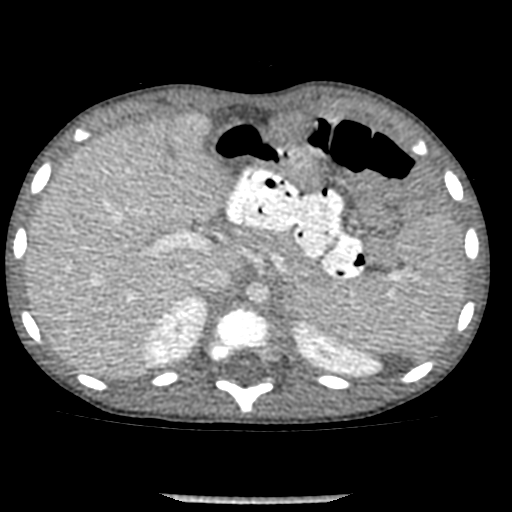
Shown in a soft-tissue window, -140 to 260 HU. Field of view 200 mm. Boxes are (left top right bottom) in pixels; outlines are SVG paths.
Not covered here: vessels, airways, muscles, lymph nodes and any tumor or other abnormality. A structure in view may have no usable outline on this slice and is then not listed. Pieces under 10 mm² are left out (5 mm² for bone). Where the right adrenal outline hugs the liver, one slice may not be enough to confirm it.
Transverse CT slice, male aged 3, with intravenous and oral contrast.
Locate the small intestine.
Outline M300 106L350 110L385 124L417 156L437 169L453 204L454 215L427 212L408 220L398 229L394 241L400 265L389 270L369 267L365 240L351 233L344 221L347 200L327 177L320 160L308 150L278 138L266 125L270 115Z.
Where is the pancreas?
Outline M234 228L250 229L289 239L312 267L333 280H352L377 270L388 277L391 286L384 294L362 303H339L317 297L301 289L288 277L284 260L278 253L254 249L236 242L231 235V230Z.
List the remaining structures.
- Spinal canal: (226 351 263 385)
- Liver: outline M196 111L212 116L205 150L230 176L220 208L202 226V231L239 256L243 267L220 291L183 295L157 314L138 347L139 360L148 370L142 378L115 381L83 373L51 347L28 302L26 254L38 201L61 163L88 140L127 124Z
- Spleen: outline M434 214L450 218L458 225L465 272L459 315L436 351L421 356L371 353L314 325L297 309L291 296L293 288L344 306L373 302L397 288L411 276L397 250L398 234L413 220Z
- Stomach: outline M238 117L256 121L279 142L302 150L316 159L320 165L317 182L311 187H301L277 171L258 163H227L216 159L209 149L212 134L224 122Z
- Large intestine: outline M246 164L272 170L304 191H311L323 183L333 187L345 202L341 219L346 231L364 243L367 256L364 270L353 277H333L318 268L289 233L226 220L224 204Z
- Right kidney: outline M192 295L201 298L206 303L207 315L203 329L191 351L185 357L167 365L151 367L145 364L140 357V349L155 320L170 305Z
- Left kidney: outline M297 321L305 322L343 344L374 357L380 363L379 370L369 377L358 378L337 375L311 364L303 357L296 346L293 326Z
- Bones: (13 228 26 258); (22 312 40 342); (31 163 50 193); (77 132 84 138); (78 374 105 390); (153 372 177 385); (208 309 274 362); outline M220 380H225L234 383L237 386L244 389L267 382H269L272 385V387L270 390L260 394L252 402L251 409L249 411H243L235 398L229 392L220 389L216 385V383Z; (318 375 348 388); (402 362 432 382); (416 144 425 152); (444 171 462 200); (458 302 473 330); (464 229 478 258)
- Skin surface: outline M318 80L367 88L408 109L443 142L472 185L488 237L490 278L481 321L469 347L454 368L432 388L390 411L360 420L314 425H203L123 417L91 406L50 378L23 346L1 292V284L4 285L1 237L22 182L50 139L90 106L141 88L186 83L260 92Z